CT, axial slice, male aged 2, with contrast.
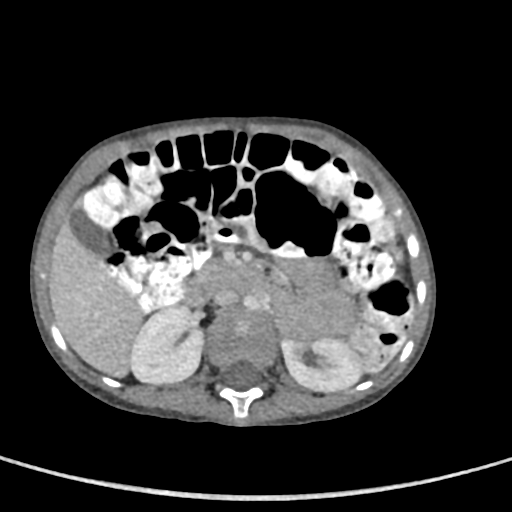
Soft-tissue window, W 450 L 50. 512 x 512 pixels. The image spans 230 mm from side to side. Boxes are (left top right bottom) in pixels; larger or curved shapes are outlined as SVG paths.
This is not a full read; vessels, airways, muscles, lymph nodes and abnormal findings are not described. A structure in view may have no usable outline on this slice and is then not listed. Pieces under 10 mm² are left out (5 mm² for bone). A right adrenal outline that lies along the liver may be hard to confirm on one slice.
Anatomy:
The spinal canal is at (222 360 261 390). Liver: outline M62 222L67 224L80 246L141 309L143 318L131 341L129 368L123 377L101 371L81 358L54 317L49 297V273Z. Gallbladder: outline M76 205L82 206L89 218L103 231L108 246L100 257L89 253L78 241L70 228L67 220V212L69 209Z. Duodenum at outline M214 257L221 258L238 266H249L253 269V274L246 278L230 281L202 304L191 306L185 299L188 280L208 260Z. The small intestine is at outline M225 165H248L255 169L246 244L215 241L211 256L195 270L190 250L180 245L163 227L146 230L126 249L117 244L112 228L124 216L145 215L149 211L164 192L161 176L177 170L194 171Z; outline M260 258H333L339 286L359 301V314L349 334L346 337L322 335L304 341L281 334L273 317L272 295L257 281L252 265L254 260Z. The large intestine is at outline M226 128L250 133L257 130L280 132L333 150L349 159L357 172L373 183L380 193L404 255L414 301V320L405 343L379 373H364L360 356L348 341L362 306L358 297L340 285L337 258L271 256L257 251L250 244L248 227L254 209L253 187L257 171L249 164L228 163L163 173L159 176L162 191L146 212L123 215L110 229L115 243L125 250L154 229L166 230L179 246L187 249L193 269L186 279L181 303L166 305L147 316L142 306L98 262L110 245L103 228L87 213L83 197L88 189L100 182L108 164L131 150L150 148L154 141L162 138Z. The right kidney is at outline M172 305L183 306L191 312L189 324L175 342L178 345L192 332L199 330L202 333L199 363L194 372L181 381L169 384L145 383L140 381L131 369L130 354L134 338L150 317Z. The left kidney is at outline M323 337H332L345 342L357 355L361 364V375L352 385L335 391H316L297 382L289 373L282 353L281 340L286 338L307 343Z. The skeleton is at (52 328 64 347); (106 379 117 385); outline M226 388L237 392H244L253 388H257L260 390L261 393L259 396L250 402L246 414L242 417H239L235 414L231 402L221 394V392Z; (359 383 369 388); (401 343 412 359); (408 236 418 255); (418 283 425 300). The outer skin contour is at outline M233 117L309 119L349 134L394 177L421 222L435 275V309L429 337L410 372L383 397L359 411L310 423L249 427L141 415L114 407L76 384L52 357L40 335L30 295L32 245L49 199L76 161L106 138L141 126L183 119Z.